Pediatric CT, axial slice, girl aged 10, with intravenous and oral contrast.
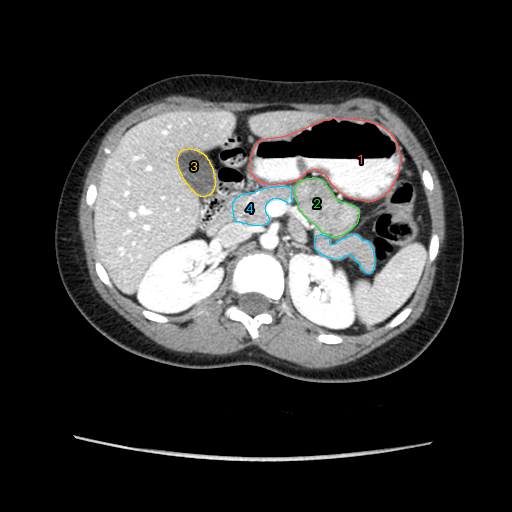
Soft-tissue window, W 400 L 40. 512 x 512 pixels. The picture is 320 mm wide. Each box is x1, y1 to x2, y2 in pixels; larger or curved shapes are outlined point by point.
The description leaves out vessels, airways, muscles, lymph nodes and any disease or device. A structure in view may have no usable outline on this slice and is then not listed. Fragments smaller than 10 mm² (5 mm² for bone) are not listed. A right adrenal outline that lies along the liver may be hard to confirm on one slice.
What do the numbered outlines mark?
1: stomach
2: small intestine
3: gallbladder
4: pancreas
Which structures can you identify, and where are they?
Spinal canal: x1=240 y1=293 x2=268 y2=315
Liver: outline [180, 110, 227, 111, 235, 118, 234, 126, 228, 137, 217, 145, 205, 148, 185, 146, 176, 153, 177, 173, 199, 201, 197, 224, 190, 234, 166, 247, 148, 263, 134, 291, 128, 294, 107, 272, 96, 244, 94, 218, 102, 172, 119, 141, 132, 128, 159, 114]; x1=249 y1=112 x2=321 y2=136
Gallbladder: x1=177 y1=148 x2=215 y2=196
Spleen: outline [416, 243, 424, 248, 426, 256, 411, 294, 398, 308, 382, 320, 372, 324, 361, 321, 356, 309, 355, 285, 359, 281, 365, 281, 371, 285, 375, 277, 402, 248]
Stomach: outline [331, 118, 374, 122, 394, 137, 400, 153, 399, 170, 383, 196, 368, 202, 348, 197, 316, 169, 307, 171, 298, 179, 276, 184, 263, 183, 251, 174, 250, 156, 259, 140, 291, 134]
Pancreas: x1=232 y1=186 x2=292 y2=225; outline [320, 234, 325, 235, 329, 238, 329, 242, 331, 244, 334, 244, 338, 240, 352, 234, 357, 234, 363, 240, 367, 240, 373, 249, 373, 270, 370, 273, 366, 273, 350, 255, 346, 255, 340, 259, 332, 259, 318, 252, 314, 247, 314, 237]
Duodenum: outline [227, 204, 231, 205, 231, 217, 214, 235, 209, 235, 206, 232, 207, 227, 217, 219]; x1=288 y1=218 x2=306 y2=242
Small intestine: x1=294 y1=177 x2=359 y2=237
Large intestine: outline [234, 134, 241, 136, 240, 144, 245, 149, 247, 156, 246, 161, 241, 167, 245, 176, 245, 182, 240, 191, 227, 198, 218, 214, 202, 230, 200, 229, 200, 221, 203, 204, 216, 192, 217, 188, 217, 173, 220, 167, 220, 147]; x1=373 y1=179 x2=418 y2=262
Left adrenal gland: x1=291 y1=241 x2=309 y2=249
Right kidney: outline [197, 239, 203, 240, 207, 245, 207, 259, 202, 271, 223, 268, 223, 275, 217, 288, 180, 312, 166, 313, 145, 307, 138, 300, 137, 290, 150, 265, 166, 250]
Left kidney: outline [300, 252, 324, 257, 330, 261, 334, 270, 336, 268, 343, 270, 351, 292, 355, 316, 347, 327, 329, 328, 318, 325, 296, 309, 290, 296, 289, 262, 295, 254]
Skeleton: x1=86 y1=185 x2=96 y2=205; x1=96 y1=263 x2=109 y2=284; x1=143 y1=310 x2=167 y2=322; outline [232, 307, 242, 311, 252, 319, 260, 314, 266, 313, 271, 317, 272, 320, 269, 323, 260, 324, 257, 328, 258, 335, 254, 338, 240, 321, 234, 320, 229, 316, 227, 311]; x1=233 y1=253 x2=283 y2=299; x1=318 y1=334 x2=341 y2=344; x1=390 y1=308 x2=410 y2=326; x1=423 y1=171 x2=433 y2=189; x1=429 y1=235 x2=438 y2=259
Outer skin contour: outline [187, 74, 220, 74, 263, 80, 366, 82, 396, 94, 418, 114, 457, 192, 463, 221, 463, 258, 451, 310, 434, 339, 412, 361, 381, 377, 346, 383, 305, 381, 252, 365, 205, 369, 179, 367, 120, 347, 76, 307, 60, 277, 54, 240, 58, 204, 70, 168, 93, 132, 125, 100, 154, 82]